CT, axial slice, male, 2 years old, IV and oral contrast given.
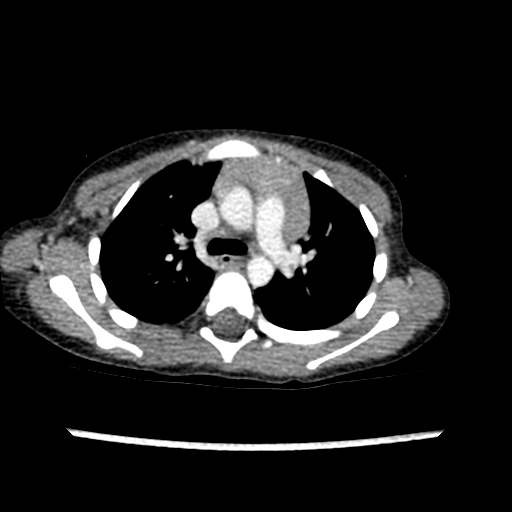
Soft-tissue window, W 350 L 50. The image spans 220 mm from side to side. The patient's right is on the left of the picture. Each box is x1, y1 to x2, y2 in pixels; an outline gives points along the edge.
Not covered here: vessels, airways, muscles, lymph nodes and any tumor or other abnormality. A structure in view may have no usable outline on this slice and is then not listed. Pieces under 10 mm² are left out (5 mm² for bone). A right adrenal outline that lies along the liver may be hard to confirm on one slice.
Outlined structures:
Vertebral canal at outline [223, 310, 233, 310, 243, 321, 243, 329, 237, 335, 232, 337, 225, 337, 220, 334, 214, 327, 213, 321, 215, 317]. The right lung is at outline [181, 161, 192, 166, 202, 167, 210, 163, 219, 166, 208, 196, 191, 210, 190, 220, 195, 232, 191, 236, 179, 234, 175, 237, 178, 248, 182, 251, 191, 248, 212, 271, 213, 277, 191, 313, 174, 322, 150, 321, 121, 308, 108, 292, 100, 263, 102, 238, 145, 182]. The left lung is at outline [307, 177, 330, 188, 359, 213, 373, 245, 373, 263, 371, 279, 363, 295, 344, 317, 322, 327, 295, 329, 271, 321, 257, 301, 256, 291, 268, 286, 277, 276, 289, 282, 300, 276, 304, 279, 309, 263, 319, 253, 316, 246, 304, 249, 313, 236]. Thymus: outline [244, 157, 277, 158, 292, 165, 300, 173, 309, 205, 309, 222, 300, 236, 291, 241, 285, 237, 284, 223, 287, 208, 279, 195, 268, 194, 259, 199, 253, 189, 242, 181, 234, 182, 223, 195, 216, 192, 215, 183, 224, 164, 231, 159]. The esophagus is at x1=219 y1=256 x2=246 y2=267. The bone is at outline [59, 275, 64, 275, 71, 281, 83, 308, 100, 327, 115, 337, 136, 346, 141, 351, 141, 355, 138, 356, 128, 349, 119, 346, 103, 348, 98, 345, 96, 336, 86, 321, 50, 287, 50, 280, 53, 277]; x1=88 y1=238 x2=100 y2=265; x1=91 y1=274 x2=105 y2=303; x1=110 y1=309 x2=136 y2=328; outline [136, 182, 138, 182, 138, 184, 134, 192, 119, 212, 116, 215, 114, 215, 113, 213, 116, 206, 128, 189]; outline [205, 327, 208, 328, 216, 338, 225, 342, 239, 342, 249, 329, 253, 330, 256, 337, 242, 345, 232, 356, 230, 361, 225, 361, 221, 352, 200, 333, 201, 329]; outline [228, 272, 238, 273, 245, 280, 249, 288, 251, 305, 253, 307, 251, 317, 241, 314, 232, 305, 227, 305, 212, 315, 209, 315, 206, 312, 206, 307, 210, 300, 210, 291, 215, 281, 222, 274]; outline [230, 140, 238, 140, 245, 142, 252, 146, 257, 153, 251, 156, 225, 156, 213, 158, 208, 156, 210, 151, 216, 146]; outline [260, 318, 274, 326, 286, 330, 329, 330, 336, 331, 338, 332, 338, 334, 335, 337, 313, 344, 295, 344, 290, 342, 282, 342, 269, 336, 260, 328, 258, 324]; x1=262 y1=340 x2=271 y2=348; outline [389, 311, 394, 311, 398, 315, 398, 320, 394, 325, 387, 329, 379, 331, 347, 351, 324, 360, 312, 369, 307, 366, 311, 361, 330, 354, 364, 336, 375, 326, 381, 317]; x1=314 y1=170 x2=331 y2=185; x1=356 y1=292 x2=375 y2=318; x1=360 y1=205 x2=378 y2=235; x1=373 y1=253 x2=386 y2=281. Body surface (skin): outline [198, 128, 243, 128, 306, 136, 351, 150, 379, 168, 399, 197, 408, 246, 437, 273, 447, 289, 448, 310, 436, 333, 402, 359, 376, 369, 315, 382, 259, 383, 165, 376, 95, 363, 64, 351, 21, 323, 1, 301, 1, 231, 50, 209, 80, 172, 104, 154, 155, 134].